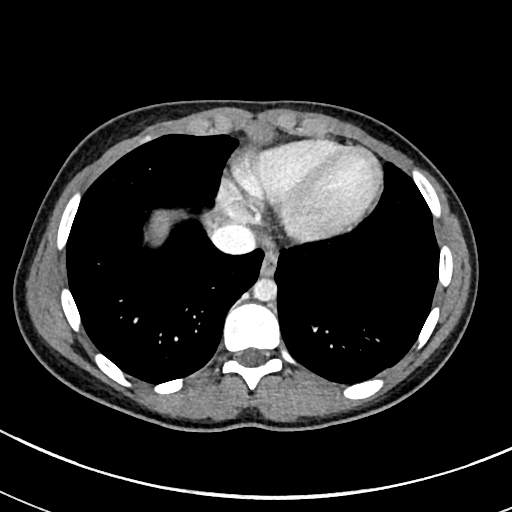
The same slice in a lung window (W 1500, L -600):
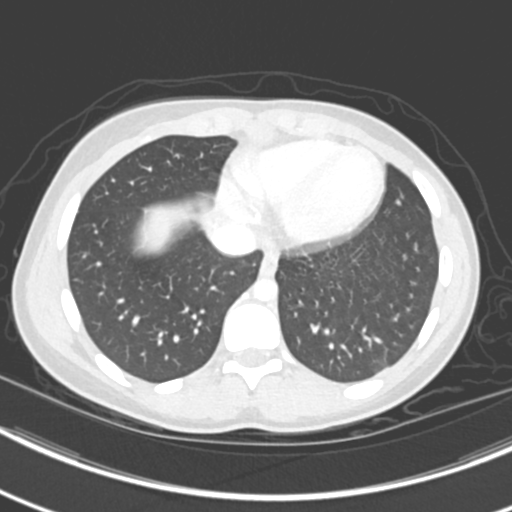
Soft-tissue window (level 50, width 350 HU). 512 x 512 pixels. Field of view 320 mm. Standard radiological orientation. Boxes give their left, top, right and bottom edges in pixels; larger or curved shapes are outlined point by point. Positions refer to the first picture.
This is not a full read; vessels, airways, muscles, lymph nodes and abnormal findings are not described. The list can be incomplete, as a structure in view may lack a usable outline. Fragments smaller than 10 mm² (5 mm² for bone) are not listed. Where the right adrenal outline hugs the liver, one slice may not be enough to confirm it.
Axial CT, 12 y, girl, contrast given.
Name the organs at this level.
Right lung, liver, heart, spinal canal, esophagus and left lung.
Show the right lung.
Outline (171, 134) (228, 136) (236, 141) (236, 145) (221, 168) (213, 194) (203, 193) (204, 197) (192, 201) (143, 209) (137, 248) (144, 252) (159, 252) (175, 232) (194, 222) (222, 254) (243, 256) (260, 250) (263, 256) (255, 280) (226, 311) (221, 334) (211, 356) (199, 368) (182, 377) (153, 383) (119, 367) (91, 339) (70, 290) (66, 249) (74, 219) (88, 189) (133, 150).
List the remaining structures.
Liver: outline (155, 209) (182, 210) (185, 212) (186, 216) (182, 220) (174, 223) (169, 227) (166, 237) (159, 245) (151, 246) (144, 241) (143, 235) (148, 217) (150, 213)
Heart: outline (298, 136) (335, 137) (371, 149) (381, 164) (382, 190) (367, 215) (340, 234) (303, 242) (270, 243) (224, 212) (219, 195) (220, 181) (238, 153) (267, 142)
Spinal canal: left=240, top=348, right=263, bottom=367
Esophagus: left=259, top=251, right=277, bottom=277
Left lung: outline (387, 163) (409, 178) (429, 209) (439, 253) (437, 280) (427, 316) (415, 340) (392, 365) (360, 381) (333, 381) (309, 369) (286, 346) (280, 328) (278, 284) (274, 275) (283, 251) (287, 253) (298, 248) (305, 256) (307, 253) (302, 247) (306, 244) (330, 246) (334, 240) (349, 237) (380, 203)
Skeleton: outline (77, 194) (79, 196) (77, 209) (71, 222) (67, 238) (64, 244) (59, 248) (57, 244) (59, 224) (66, 206) (70, 200); outline (64, 290) (67, 290) (70, 293) (79, 315) (79, 323) (77, 330) (75, 330) (70, 325) (62, 307) (61, 296); outline (98, 354) (102, 355) (114, 364) (120, 370) (124, 379) (129, 385) (123, 385) (106, 374) (96, 362) (95, 358); left=155, top=379, right=181, bottom=394; outline (272, 359) (278, 359) (281, 362) (281, 368) (277, 371) (272, 371) (264, 374) (258, 380) (255, 387) (252, 389) (249, 387) (244, 378) (239, 373) (225, 373) (222, 370) (224, 364) (232, 360) (244, 367) (251, 368) (265, 365) (268, 361); left=224, top=304, right=279, bottom=351; left=283, top=352, right=292, bottom=361; left=344, top=380, right=382, bottom=399; outline (414, 172) (417, 172) (422, 175) (433, 188) (438, 198) (440, 206) (439, 215) (434, 214) (428, 205) (414, 180); outline (434, 308) (438, 309) (438, 319) (426, 341) (419, 347) (418, 346) (420, 332) (428, 316); left=439, top=246, right=452, bottom=285
Outer skin contour: outline (179, 100) (305, 100) (342, 106) (371, 116) (398, 132) (442, 174) (459, 198) (471, 224) (479, 275) (467, 327) (451, 355) (427, 382) (391, 407) (328, 427) (303, 431) (240, 427) (196, 432) (157, 425) (98, 403) (70, 388) (42, 365) (18, 327) (13, 305) (13, 282) (26, 238) (46, 192) (74, 148) (102, 123) (135, 108)